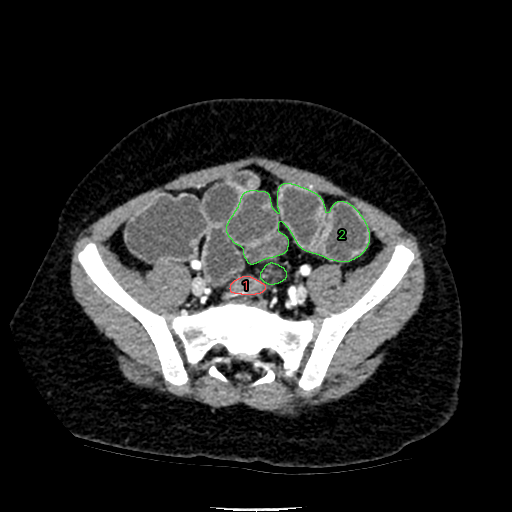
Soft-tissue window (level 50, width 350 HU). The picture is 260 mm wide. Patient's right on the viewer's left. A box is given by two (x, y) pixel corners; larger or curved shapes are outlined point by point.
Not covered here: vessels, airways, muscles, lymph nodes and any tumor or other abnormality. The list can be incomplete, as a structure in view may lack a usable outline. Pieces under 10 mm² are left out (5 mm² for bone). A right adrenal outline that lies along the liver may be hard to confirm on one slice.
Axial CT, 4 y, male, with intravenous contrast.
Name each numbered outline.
1: rectum
2: large intestine
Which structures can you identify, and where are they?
Small intestine: outline (242, 169) (254, 172) (260, 184) (241, 192) (236, 207) (223, 226) (229, 240) (240, 251) (245, 266) (223, 284) (214, 286) (204, 277) (201, 260) (205, 235) (197, 244) (199, 256) (184, 261) (165, 259) (146, 263) (125, 245) (127, 221) (156, 194) (174, 196) (186, 192) (199, 199) (209, 187)
Large intestine: outline (283, 183) (295, 184) (316, 193) (322, 199) (326, 212) (337, 201) (352, 205) (369, 231) (365, 250) (349, 261) (328, 259) (302, 249) (280, 221) (278, 230) (288, 239) (287, 250) (256, 263) (248, 263) (243, 249) (228, 236) (226, 225) (242, 194) (249, 190) (267, 192) (272, 207) (278, 213) (277, 191); (260, 262)-(286, 284)
Rectum: (229, 276)-(265, 294)
Bones: outline (90, 243) (95, 245) (103, 264) (120, 287) (142, 307) (165, 320) (187, 377) (184, 383) (177, 385) (166, 379) (154, 343) (141, 322) (104, 293) (88, 275) (78, 259) (78, 255); outline (227, 304) (255, 307) (293, 322) (309, 320) (313, 324) (312, 337) (303, 349) (297, 368) (287, 374) (289, 369) (284, 366) (284, 359) (270, 347) (263, 347) (255, 354) (248, 355) (232, 353) (220, 342) (211, 346) (195, 363) (189, 361) (184, 342) (172, 327) (174, 318) (181, 316) (183, 311) (191, 316); (209, 366)-(225, 381); (254, 366)-(274, 385); outline (398, 245) (406, 247) (414, 255) (401, 279) (347, 330) (319, 385) (309, 390) (301, 387) (299, 381) (323, 321) (350, 308) (370, 289) (387, 267)
Skin surface: outline (217, 98) (297, 99) (343, 112) (391, 143) (428, 187) (445, 223) (447, 255) (459, 296) (463, 334) (459, 397) (449, 419) (435, 432) (383, 459) (331, 468) (294, 469) (168, 457) (102, 445) (80, 437) (65, 425) (38, 389) (16, 343) (12, 321) (48, 248) (68, 196) (93, 165) (141, 123) (185, 104)